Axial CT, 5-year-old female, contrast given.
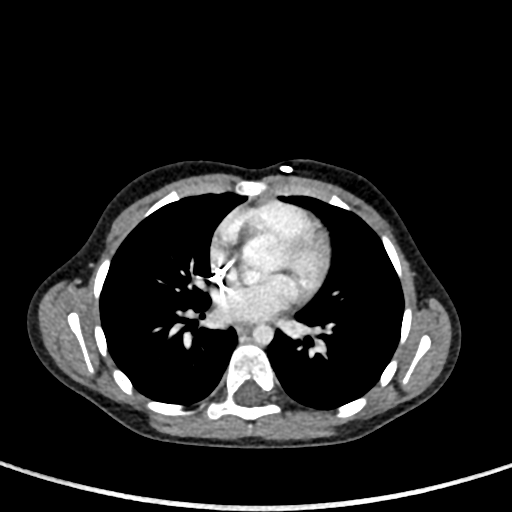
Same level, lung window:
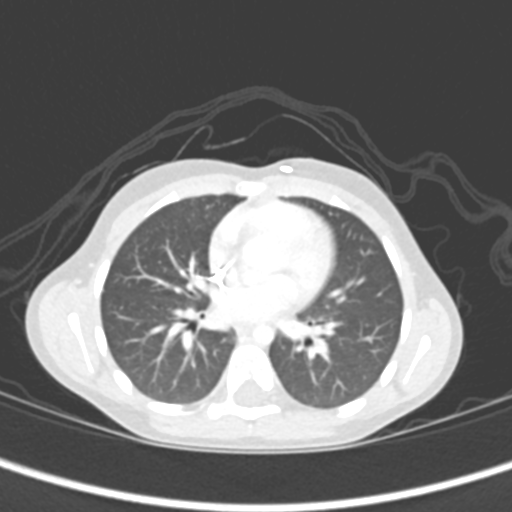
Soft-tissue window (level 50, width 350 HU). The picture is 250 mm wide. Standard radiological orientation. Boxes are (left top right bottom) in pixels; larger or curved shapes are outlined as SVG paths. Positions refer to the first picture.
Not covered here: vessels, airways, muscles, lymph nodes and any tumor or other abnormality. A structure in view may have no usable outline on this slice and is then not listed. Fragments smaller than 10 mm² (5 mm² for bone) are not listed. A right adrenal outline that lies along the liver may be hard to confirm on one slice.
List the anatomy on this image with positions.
- Spinal canal: outline M245 380H253L262 390V399L260 403L255 406H243L237 401L236 390Z
- Right lung: outline M206 194H234L243 199L221 218L211 233L207 252L209 275L195 272L193 256L187 270L178 269L187 281L185 287L191 292L195 293L197 289L206 294L209 304L200 311L193 307L175 309V320L167 330L163 346L180 333L181 344L187 353L185 362L200 330L227 332L231 329L235 333V344L219 380L204 397L190 403L159 401L139 390L114 360L102 326L100 297L118 249L140 223L169 204Z; about 42.8 cm² on this slice
- Left lung: outline M295 196L314 198L362 220L381 242L403 297L399 338L378 379L358 397L327 409L305 405L293 398L283 387L268 356V348L276 333L280 332L297 342L295 349L298 352L304 350L310 360L317 354L327 360L328 346L324 337L330 336L337 325L334 321L309 325L296 316L324 285L333 265L334 245L326 223L311 209L292 202L290 199Z; about 36.6 cm² on this slice
- Heart: outline M255 200L280 201L308 211L325 228L330 245L329 265L314 294L295 311L267 323L240 321L233 317L216 295L211 279L210 250L216 229L232 211Z; about 28.2 cm² on this slice
- Esophagus: (236 323 252 335)
- Skeleton: outline M72 313L76 314L78 318L79 328L85 352L91 364V369H89L81 344L68 322V317Z; (94 262 108 294); (96 328 105 353); (114 371 131 392); (149 402 181 415); (150 193 177 211); outline M246 345L256 346L263 352L271 371L272 385L269 389H265L253 377H248L237 387L230 397L239 406L247 408L275 406L277 410L252 419H246L231 413H225L213 418L209 415L208 410L212 405L221 404L229 397L228 372L232 357L238 349Z; (236 182 263 195); (331 197 344 206); (340 399 364 417); (381 362 395 384); (384 239 400 271); (402 311 411 338); outline M425 336L429 339V347L415 363L407 379L404 381L414 361L420 341Z
- Outer skin contour: outline M302 159L350 170L372 183L393 206L448 294L460 325L459 352L447 379L428 399L369 434L333 447L278 452L189 449L159 443L130 430L58 380L41 362L27 328L32 297L42 282L84 243L105 208L127 184L150 170L181 161L206 160L261 167Z